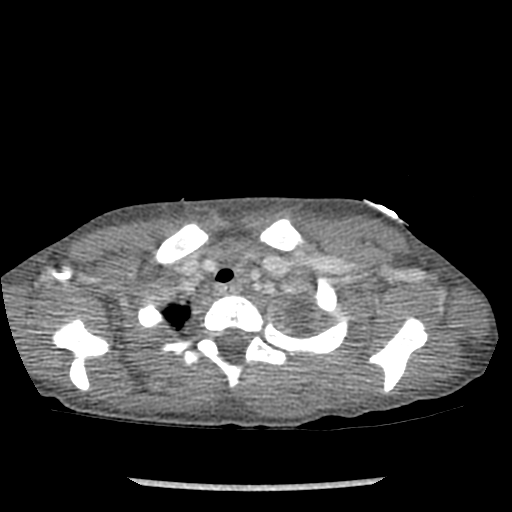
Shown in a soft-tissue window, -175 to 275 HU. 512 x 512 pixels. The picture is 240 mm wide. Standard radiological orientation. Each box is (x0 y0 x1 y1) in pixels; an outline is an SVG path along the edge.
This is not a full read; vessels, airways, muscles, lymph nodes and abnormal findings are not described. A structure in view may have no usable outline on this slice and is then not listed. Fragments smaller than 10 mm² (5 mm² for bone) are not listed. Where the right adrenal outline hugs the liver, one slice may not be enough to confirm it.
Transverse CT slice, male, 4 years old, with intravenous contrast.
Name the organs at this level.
Right lung, esophagus and spinal canal.
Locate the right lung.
At (168 306 188 325).
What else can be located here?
Esophagus: (214 282 238 295)
Spinal canal: (217 327 247 357)
Bones: outline M76 319H79L92 335L101 338L108 345L107 351L101 355L88 356L84 359L83 365L89 384L88 388L85 390L76 386L69 375L71 364L75 359V354L70 349L58 347L53 342V336L55 333L62 326Z; (138 304 161 327); outline M188 224H195L207 235V239L198 248L171 263H162L158 261L156 258V253L163 242Z; (163 342 189 353); (184 351 197 364); outline M204 339H210L215 344L217 348V356L223 362H225L228 365L240 368L237 377V383L233 386L230 385L228 376L224 371L198 348V343Z; (203 295 262 331); (246 337 285 364); (260 219 302 250); outline M320 278L326 279L333 289L336 296L335 311L341 317L346 318V334L341 343L330 352L314 353L301 350L290 352L269 342L264 332L269 323L287 336L304 339L316 336L339 322V318L333 312L321 308L317 303L315 296L318 288V280Z; outline M409 318L418 320L423 325L427 338L420 347L410 354L404 372L395 385L390 390L385 391L383 383L385 380V374L383 368L376 363L370 362L369 359L385 347Z
Skin surface: outline M256 196L365 200L396 214L423 242L463 273L486 298L493 313L496 334L490 356L480 373L461 388L442 397L358 417L323 419L286 429L173 427L90 417L68 409L37 386L21 357L1 303L2 275L88 221L118 208L161 201Z